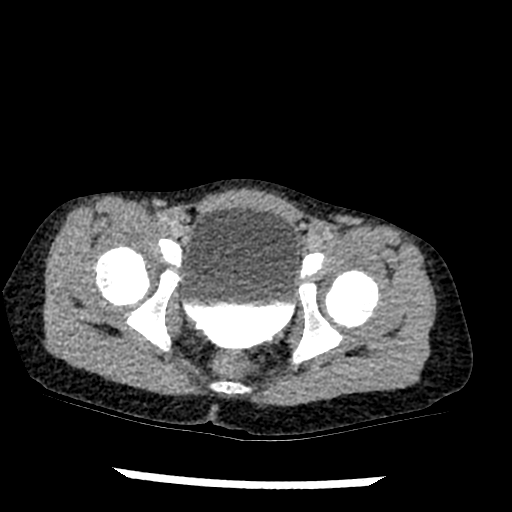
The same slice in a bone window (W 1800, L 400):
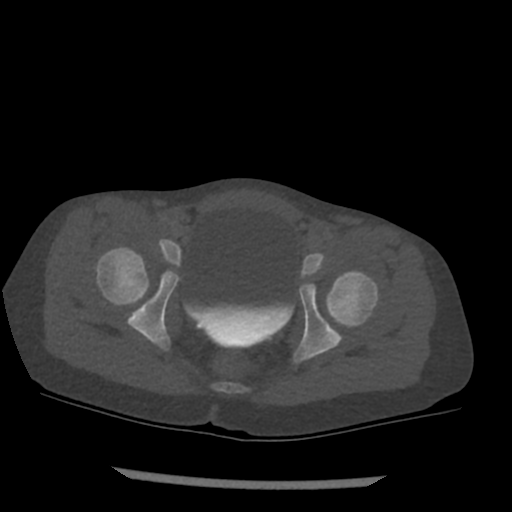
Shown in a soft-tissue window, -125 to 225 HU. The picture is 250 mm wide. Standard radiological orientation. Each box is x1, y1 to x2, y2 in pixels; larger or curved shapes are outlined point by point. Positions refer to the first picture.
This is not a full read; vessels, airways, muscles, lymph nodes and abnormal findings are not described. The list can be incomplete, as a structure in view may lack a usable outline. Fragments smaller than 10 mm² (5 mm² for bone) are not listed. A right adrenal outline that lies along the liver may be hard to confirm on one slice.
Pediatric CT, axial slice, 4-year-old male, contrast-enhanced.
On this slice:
Bladder: outline [226, 206, 273, 211, 293, 225, 299, 241, 297, 293, 290, 320, 267, 341, 244, 348, 217, 345, 199, 333, 184, 314, 180, 299, 186, 237, 201, 215]. Rectum at x1=207 y1=348 x2=259 y2=379. Head of the right femur: outline [116, 247, 127, 247, 136, 251, 143, 260, 148, 277, 148, 288, 145, 295, 137, 302, 129, 305, 115, 305, 111, 303, 103, 295, 97, 282, 96, 267, 98, 260, 108, 250]. Head of the left femur: x1=325 y1=271 x2=378 y2=327. Remaining bones at outline [167, 270, 171, 270, 175, 273, 179, 279, 170, 294, 165, 307, 164, 324, 166, 327, 166, 333, 169, 337, 169, 344, 166, 347, 168, 349, 165, 350, 129, 325, 127, 319, 134, 310, 154, 295, 158, 289, 161, 275]; x1=158 y1=239 x2=181 y2=266; x1=212 y1=382 x2=248 y2=393; outline [305, 283, 312, 283, 315, 286, 317, 310, 342, 338, 336, 346, 296, 363, 294, 361, 294, 353, 300, 343, 304, 329, 304, 307, 300, 298, 299, 288]; x1=301 y1=253 x2=323 y2=277. Body surface (skin) at outline [227, 179, 255, 179, 279, 184, 324, 202, 381, 218, 430, 245, 451, 274, 465, 317, 472, 353, 471, 368, 465, 382, 450, 395, 418, 411, 325, 431, 278, 436, 142, 419, 66, 397, 38, 382, 27, 368, 14, 338, 2, 290, 41, 223, 59, 206, 82, 196, 117, 191, 177, 190].